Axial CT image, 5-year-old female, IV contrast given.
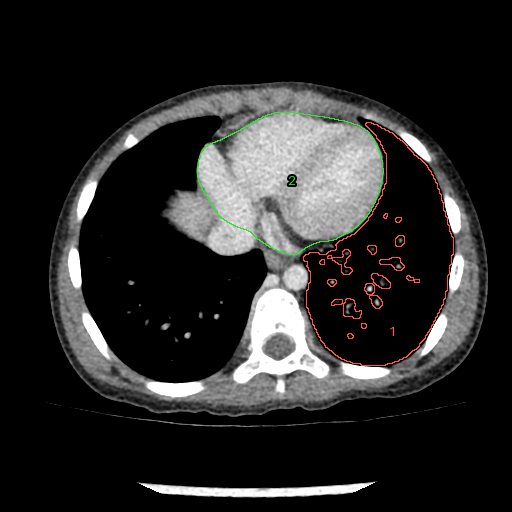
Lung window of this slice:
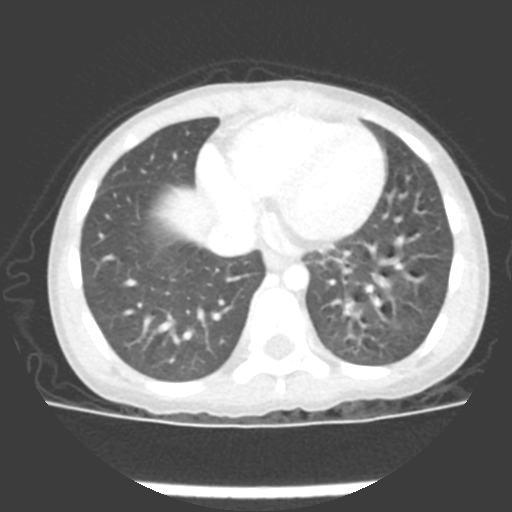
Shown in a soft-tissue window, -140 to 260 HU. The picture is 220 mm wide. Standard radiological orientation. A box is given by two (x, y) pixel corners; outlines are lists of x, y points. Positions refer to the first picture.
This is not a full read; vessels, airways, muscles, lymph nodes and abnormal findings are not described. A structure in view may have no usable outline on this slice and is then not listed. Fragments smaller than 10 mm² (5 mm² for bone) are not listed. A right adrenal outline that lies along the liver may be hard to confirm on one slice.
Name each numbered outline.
1: left lung
2: heart
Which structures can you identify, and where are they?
| Label | Position |
|---|---|
| Right lung | outline (207, 116) (215, 116) (219, 124) (197, 154) (194, 185) (172, 187) (162, 197) (154, 214) (169, 232) (214, 250) (221, 256) (229, 258) (259, 251) (265, 274) (251, 297) (245, 324) (226, 361) (212, 373) (198, 379) (163, 381) (145, 375) (123, 361) (98, 326) (82, 287) (80, 236) (84, 219) (104, 175) (125, 152) (165, 126) with a hole (168, 315) (174, 323) (164, 332) (159, 332) (157, 328); area 52.8 cm² |
| Liver | (170, 192)-(214, 239); area 2.9 cm² |
| Heart | outline (274, 112) (324, 116) (357, 124) (372, 136) (382, 160) (381, 185) (367, 216) (336, 239) (314, 243) (296, 254) (273, 249) (249, 231) (221, 218) (197, 177) (198, 159) (205, 146); area 36.3 cm² |
| Vertebral canal | (265, 334)-(291, 359) |
| Esophagus | (265, 250)-(292, 271) |
| Left lung | outline (366, 122) (392, 132) (427, 165) (441, 194) (453, 237) (447, 290) (431, 328) (416, 349) (406, 357) (385, 365) (361, 365) (335, 355) (320, 340) (306, 307) (310, 272) (303, 256) (309, 252) (325, 254) (334, 250) (339, 240) (353, 234) (372, 213) (386, 182) (386, 154) with a hole (345, 249) (350, 252) (344, 263) (352, 270) (348, 274) (344, 274) (341, 265) (332, 259) (342, 257) with a hole (392, 257) (400, 259) (404, 266) (400, 270) (379, 262) with a hole (373, 273) (384, 277) (390, 286) (382, 288) (377, 285) (371, 277) with a hole (347, 298) (354, 301) (356, 311) (361, 311) (358, 318) (343, 314); area 37.5 cm² |
| Bone | (67, 248)-(81, 287); (77, 182)-(96, 219); (82, 313)-(109, 357); (147, 382)-(203, 397); outline (274, 288) (285, 290) (297, 302) (304, 320) (307, 347) (328, 367) (327, 374) (323, 377) (317, 377) (304, 369) (295, 369) (282, 374) (261, 371) (243, 383) (234, 379) (234, 372) (252, 353) (251, 323) (257, 301) (265, 292) with a hole (277, 331) (289, 335) (296, 344) (295, 350) (281, 360) (272, 359) (261, 349) (265, 339); (342, 364)-(389, 379); (401, 133)-(430, 160); (421, 315)-(447, 354); (445, 196)-(460, 232); (449, 255)-(464, 290) |
| Body surface (skin) | outline (276, 81) (320, 84) (374, 100) (415, 124) (448, 158) (473, 204) (486, 253) (486, 303) (471, 349) (452, 371) (419, 391) (399, 397) (350, 401) (320, 410) (285, 410) (252, 417) (168, 414) (147, 411) (101, 395) (81, 378) (68, 360) (56, 331) (50, 303) (51, 248) (60, 213) (72, 185) (98, 148) (142, 112) (203, 87) |